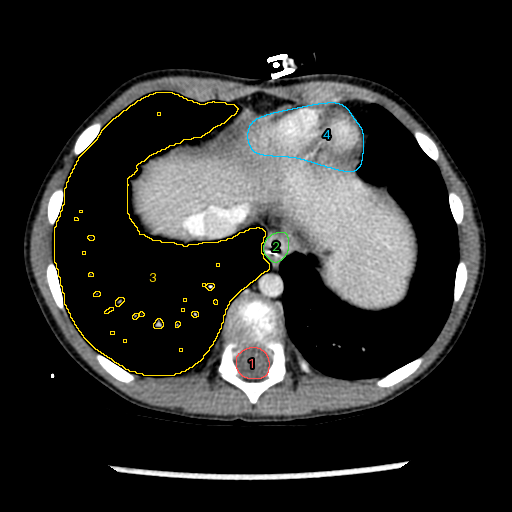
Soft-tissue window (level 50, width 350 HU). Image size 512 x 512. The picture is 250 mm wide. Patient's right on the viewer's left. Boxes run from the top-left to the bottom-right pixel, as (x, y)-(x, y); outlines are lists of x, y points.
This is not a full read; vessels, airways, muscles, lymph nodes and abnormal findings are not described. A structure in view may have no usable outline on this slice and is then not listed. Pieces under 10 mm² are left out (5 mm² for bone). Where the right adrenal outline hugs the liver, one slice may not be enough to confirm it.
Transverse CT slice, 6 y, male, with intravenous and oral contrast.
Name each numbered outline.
1: spinal canal
2: esophagus
3: right lung
4: heart
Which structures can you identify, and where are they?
Spinal canal at (236, 347)-(269, 378). Right lung: outline (155, 92) (172, 92) (200, 104) (225, 102) (234, 104) (238, 109) (224, 123) (201, 137) (170, 145) (136, 166) (137, 170) (127, 179) (127, 212) (139, 233) (153, 240) (186, 246) (225, 240) (249, 228) (259, 227) (265, 231) (261, 252) (269, 263) (267, 271) (229, 302) (221, 328) (203, 358) (174, 375) (143, 375) (129, 371) (95, 349) (70, 317) (54, 262) (54, 227) (64, 203) (66, 182) (78, 157) (113, 118) (137, 100). Left lung at outline (372, 105) (388, 112) (437, 167) (455, 223) (457, 264) (449, 311) (439, 332) (421, 354) (381, 375) (337, 377) (315, 367) (293, 341) (286, 324) (284, 278) (280, 265) (289, 256) (303, 256) (329, 295) (354, 310) (369, 314) (395, 310) (410, 296) (420, 265) (423, 238) (407, 209) (390, 190) (390, 184) (371, 181) (358, 170) (372, 133). The heart is at outline (327, 102) (345, 106) (362, 129) (362, 160) (356, 170) (338, 170) (295, 157) (263, 155) (251, 149) (247, 132) (256, 118). Esophagus: (263, 232)-(288, 262). Liver at outline (198, 151) (287, 158) (339, 170) (369, 182) (375, 191) (375, 206) (371, 215) (346, 238) (332, 244) (317, 243) (299, 229) (286, 229) (256, 207) (237, 222) (202, 233) (173, 235) (149, 228) (134, 207) (136, 183) (159, 161). Spleen at outline (381, 190) (386, 191) (409, 218) (417, 237) (418, 256) (405, 297) (387, 307) (365, 309) (333, 292) (323, 282) (321, 274) (328, 255) (370, 221). Bones: (47, 265)-(62, 306); (48, 191)-(62, 222); (75, 124)-(99, 153); (98, 356)-(132, 382); outline (273, 344) (278, 344) (282, 349) (284, 357) (284, 373) (279, 381) (270, 385) (258, 396) (255, 402) (252, 402) (242, 389) (223, 377) (219, 370) (223, 354) (226, 349) (230, 347) (229, 350) (232, 354) (232, 362) (237, 372) (236, 376) (243, 382) (259, 383) (265, 381) (268, 378) (267, 374) (273, 363) (274, 357) (274, 351) (270, 347); (246, 304)-(267, 319); outline (416, 360) (419, 360) (419, 365) (408, 376) (390, 386) (381, 386) (378, 384) (381, 380) (394, 371); (416, 133)-(438, 159); (450, 194)-(463, 222); (455, 263)-(466, 299). Skin surface: outline (163, 69) (260, 76) (272, 81) (283, 81) (306, 73) (356, 76) (389, 89) (424, 120) (471, 189) (485, 238) (483, 276) (473, 307) (449, 351) (427, 375) (390, 401) (365, 411) (257, 425) (188, 418) (139, 407) (106, 387) (68, 353) (48, 324) (28, 280) (24, 235) (30, 209) (48, 171) (81, 124) (126, 81) (145, 72).